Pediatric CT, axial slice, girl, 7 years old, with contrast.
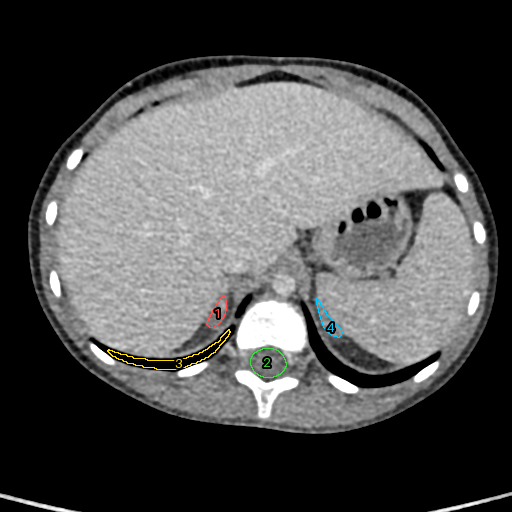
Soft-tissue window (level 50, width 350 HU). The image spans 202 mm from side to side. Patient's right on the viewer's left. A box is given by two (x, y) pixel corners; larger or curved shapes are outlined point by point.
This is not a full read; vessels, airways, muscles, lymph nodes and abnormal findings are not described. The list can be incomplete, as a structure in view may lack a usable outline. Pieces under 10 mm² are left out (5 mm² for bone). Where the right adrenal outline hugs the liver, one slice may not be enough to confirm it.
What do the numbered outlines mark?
1: right adrenal gland
2: spinal canal
3: right lung
4: left adrenal gland
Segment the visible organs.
- Liver: outline (278, 82) (319, 88) (362, 107) (412, 145) (434, 169) (442, 184) (433, 188) (368, 193) (318, 225) (299, 226) (297, 238) (263, 272) (226, 276) (206, 316) (186, 340) (170, 351) (135, 353) (101, 340) (74, 308) (58, 260) (60, 211) (78, 169) (110, 135) (146, 112) (239, 88)
- Right lung: outline (228, 329) (230, 331) (228, 336) (215, 352) (196, 363) (192, 363) (190, 365) (178, 369) (156, 369) (153, 367) (143, 367) (141, 365) (127, 363) (121, 359) (112, 356) (107, 351) (109, 349) (121, 354) (132, 356) (134, 358) (145, 358) (148, 360) (175, 360) (178, 358) (185, 358) (201, 352) (215, 342) (217, 342)
- Right adrenal gland: (206, 295)-(226, 327)
- Spinal canal: (250, 348)-(286, 377)
- Left lung: outline (309, 319) (315, 329) (315, 333) (325, 349) (340, 364) (358, 374) (363, 374) (366, 376) (387, 376) (428, 360) (428, 362) (420, 369) (400, 381) (386, 383) (384, 385) (357, 385) (335, 373) (321, 361) (310, 342)
- Stomach: outline (378, 193) (393, 193) (403, 198) (411, 217) (409, 238) (402, 253) (389, 266) (362, 277) (346, 278) (320, 257) (312, 236) (321, 225) (358, 200)
- Spleen: outline (433, 192) (448, 197) (465, 220) (473, 258) (471, 278) (461, 314) (447, 337) (426, 355) (397, 363) (361, 346) (330, 315) (318, 296) (316, 275) (324, 272) (348, 281) (391, 278) (414, 245) (424, 201)
- Left adrenal gland: (316, 298)-(342, 337)
- Bones: (46, 202)-(56, 224); (50, 271)-(60, 295); (67, 150)-(81, 168); (90, 344)-(113, 364); (178, 362)-(206, 376); outline (239, 370) (249, 371) (266, 383) (284, 377) (290, 377) (297, 380) (297, 384) (292, 388) (285, 389) (279, 392) (271, 403) (269, 414) (266, 417) (261, 417) (259, 415) (258, 401) (253, 390) (249, 386) (240, 382) (235, 375) (236, 372); outline (269, 301) (286, 304) (301, 318) (305, 341) (300, 349) (285, 350) (268, 343) (253, 348) (239, 347) (237, 342) (238, 330) (247, 312) (256, 304); (329, 376)-(357, 393); (414, 362)-(438, 381); (455, 174)-(467, 191); (468, 292)-(479, 314); (474, 222)-(485, 243)
- Skin surface: outline (218, 54) (331, 58) (386, 74) (412, 90) (435, 113) (475, 171) (489, 201) (499, 248) (497, 285) (491, 312) (475, 347) (456, 372) (404, 411) (364, 427) (337, 433) (290, 433) (187, 419) (155, 409) (89, 371) (64, 346) (46, 317) (30, 271) (28, 218) (34, 195) (52, 157) (111, 94) (131, 79) (163, 64)